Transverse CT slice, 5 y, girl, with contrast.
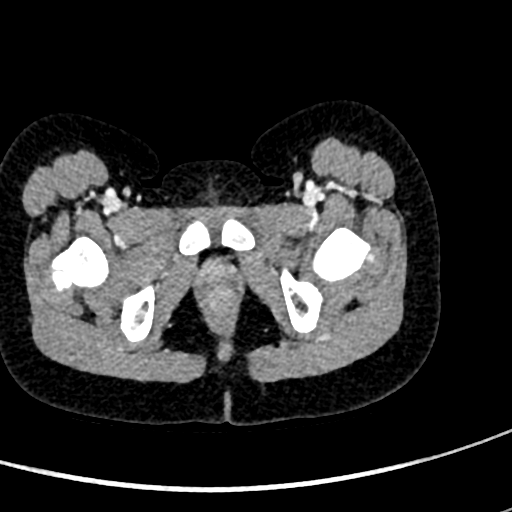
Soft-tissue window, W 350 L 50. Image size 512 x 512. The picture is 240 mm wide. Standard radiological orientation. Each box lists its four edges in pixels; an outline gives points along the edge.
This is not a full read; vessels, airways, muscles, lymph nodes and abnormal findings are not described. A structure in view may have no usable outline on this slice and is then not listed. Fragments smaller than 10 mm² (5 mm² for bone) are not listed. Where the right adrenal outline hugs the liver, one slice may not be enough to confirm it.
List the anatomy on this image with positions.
[{"structure": "rectum", "location": ["left=203, top=279, right=236, bottom=316"]},
{"structure": "right proximal femur", "location": ["left=51, top=236, right=109, bottom=289"]},
{"structure": "left proximal femur", "location": ["left=312, top=228, right=375, bottom=281"]},
{"structure": "other bones", "location": ["left=121, top=287, right=153, bottom=341", "left=180, top=222, right=209, bottom=254", "left=222, top=220, right=253, bottom=249", "left=281, top=271, right=321, bottom=331"]},
{"structure": "outer skin contour", "location": ["outline (331, 99) (362, 102) (385, 115) (417, 156) (433, 196) (440, 239) (439, 324) (425, 361) (406, 384) (371, 405) (326, 417) (255, 426) (145, 425) (83, 416) (50, 406) (23, 390) (1, 366) (0, 160) (1, 151) (24, 127) (52, 113) (85, 114) (132, 133) (164, 163) (176, 165) (199, 160) (241, 158) (259, 136) (280, 119) (308, 105)"]}]